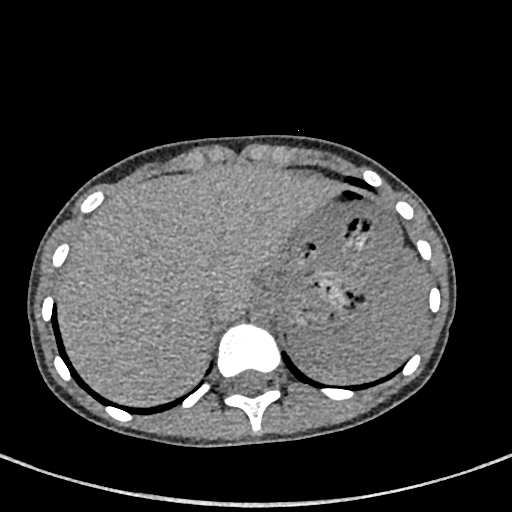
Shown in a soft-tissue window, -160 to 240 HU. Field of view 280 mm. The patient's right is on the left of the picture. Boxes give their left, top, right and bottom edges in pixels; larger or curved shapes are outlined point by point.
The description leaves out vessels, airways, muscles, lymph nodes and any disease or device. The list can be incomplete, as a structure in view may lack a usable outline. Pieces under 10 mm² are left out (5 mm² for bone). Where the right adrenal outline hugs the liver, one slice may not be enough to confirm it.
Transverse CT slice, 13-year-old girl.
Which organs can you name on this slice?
Right lung, liver, spinal canal, stomach, left lung and spleen.
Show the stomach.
Outline (345, 186) (373, 194) (392, 212) (404, 242) (400, 267) (361, 318) (320, 335) (288, 343) (280, 330) (272, 299) (259, 285) (262, 270) (289, 232).
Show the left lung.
Outline (286, 358) (308, 380) (307, 381) (299, 379) (291, 371) (285, 360); left=350, top=179, right=365, bottom=186.
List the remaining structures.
Right lung: outline (54, 323) (56, 324) (58, 336) (62, 344) (62, 350) (70, 366) (80, 378) (80, 380) (92, 392) (99, 397) (105, 399) (108, 402) (107, 403) (101, 402) (75, 379) (70, 367) (64, 360) (59, 348); left=131, top=406, right=165, bottom=412
Liver: outline (220, 165) (307, 170) (335, 178) (341, 187) (301, 217) (278, 242) (257, 274) (243, 313) (220, 332) (211, 357) (189, 389) (159, 404) (115, 401) (96, 390) (77, 372) (62, 339) (57, 305) (74, 243) (97, 207) (117, 192) (171, 172)
Spinal canal: left=228, top=370, right=270, bottom=396
Spleen: outline (409, 248) (417, 254) (425, 269) (428, 292) (426, 324) (414, 350) (395, 369) (369, 381) (334, 384) (311, 377) (292, 356) (290, 348) (362, 320) (400, 273)
Bones: left=42, top=297, right=52, bottom=320; left=53, top=244, right=68, bottom=266; left=54, top=356, right=69, bottom=380; left=81, top=192, right=103, bottom=212; left=106, top=406, right=131, bottom=421; left=183, top=384, right=208, bottom=407; left=218, top=324, right=279, bottom=377; outline (274, 390) (279, 392) (279, 396) (270, 402) (263, 410) (261, 415) (260, 428) (257, 430) (254, 430) (252, 428) (250, 418) (244, 410) (237, 406) (231, 406) (225, 402) (227, 398) (236, 394) (253, 399) (264, 394) (267, 391); left=322, top=388, right=352, bottom=400; left=364, top=171, right=381, bottom=186; left=396, top=202, right=413, bottom=219; left=403, top=355, right=419, bottom=375; left=417, top=241, right=431, bottom=259; left=429, top=288, right=440, bottom=311
Skin surface: outline (266, 134) (308, 136) (352, 148) (397, 176) (431, 211) (449, 245) (456, 295) (445, 348) (430, 377) (407, 399) (359, 425) (315, 437) (237, 447) (184, 447) (149, 441) (117, 433) (73, 411) (43, 379) (34, 355) (28, 322) (28, 284) (32, 264) (38, 245) (54, 217) (88, 180) (142, 150) (185, 140)